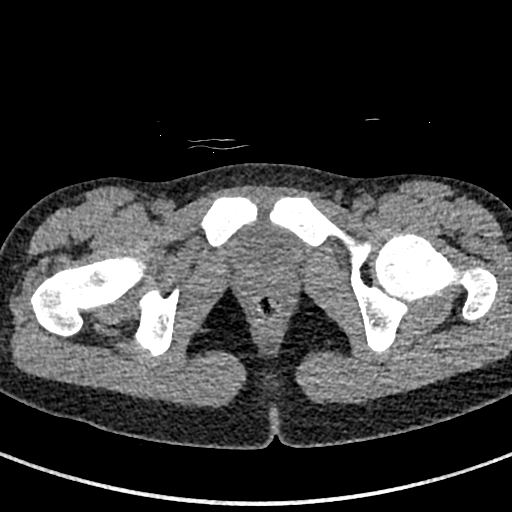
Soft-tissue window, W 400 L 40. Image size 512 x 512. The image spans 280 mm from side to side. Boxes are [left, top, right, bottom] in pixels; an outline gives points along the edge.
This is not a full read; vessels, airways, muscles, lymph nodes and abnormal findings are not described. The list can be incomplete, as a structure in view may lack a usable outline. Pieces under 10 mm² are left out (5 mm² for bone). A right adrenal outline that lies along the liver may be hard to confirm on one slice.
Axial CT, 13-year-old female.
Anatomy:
| Structure | Location |
|---|---|
| Bladder | outline 254,221 273,222 293,233 306,245 304,256 293,262 274,263 242,257 232,253 228,247 231,236 242,226 |
| Rectum | outline 260,288 276,288 284,291 288,295 291,301 291,308 286,321 281,327 276,329 260,327 251,319 248,312 248,301 250,296 |
| Upper right femur | outline 122,256 135,260 141,268 139,279 132,288 102,305 80,308 76,312 82,323 72,334 56,333 41,325 34,312 32,297 37,287 47,278 65,268 |
| Upper left femur | outline 404,233 423,237 454,270 481,266 491,272 497,282 497,292 489,310 478,319 466,319 463,309 470,289 460,282 451,281 442,288 415,299 400,297 386,289 378,278 378,258 392,238 |
| Remaining bones | outline 152,290 156,290 163,299 169,297 175,290 178,291 171,340 167,349 157,355 153,355 147,348 143,347 136,338 142,311 140,301; outline 221,197 246,198 256,207 256,215 253,220 242,224 223,243 215,246 208,241 202,221 213,203; outline 286,197 308,199 355,246 369,245 370,249 358,268 362,283 369,288 377,288 407,308 395,329 393,341 383,351 375,351 367,342 362,313 351,284 353,254 350,245 333,234 327,235 318,245 311,245 289,228 273,222 270,213 274,205 |
| Body surface (skin) | outline 242,163 292,164 362,178 398,174 443,176 479,186 510,204 510,397 428,427 368,441 327,447 274,444 260,449 238,450 170,445 118,435 44,413 1,395 0,246 1,240 29,208 56,190 88,180 123,177 162,181 |